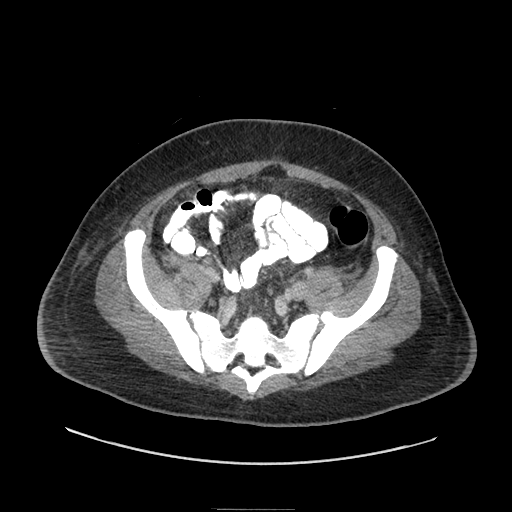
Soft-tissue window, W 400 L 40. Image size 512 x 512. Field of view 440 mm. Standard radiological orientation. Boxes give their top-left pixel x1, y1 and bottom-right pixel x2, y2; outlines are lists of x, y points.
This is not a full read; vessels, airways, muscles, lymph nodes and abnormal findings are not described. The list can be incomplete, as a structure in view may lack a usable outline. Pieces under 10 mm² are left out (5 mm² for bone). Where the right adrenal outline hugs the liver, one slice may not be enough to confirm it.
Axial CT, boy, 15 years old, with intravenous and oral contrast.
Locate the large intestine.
Outline [340, 202, 349, 204, 359, 210, 364, 211, 369, 218, 369, 235, 364, 242, 356, 247, 345, 247, 341, 245, 334, 230, 327, 220, 326, 212, 328, 208].
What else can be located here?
- Small intestine: outline [202, 186, 212, 193, 225, 190, 233, 194, 273, 194, 319, 221, 326, 231, 326, 243, 303, 262, 287, 257, 274, 262, 246, 292, 239, 296, 231, 295, 222, 289, 218, 266, 212, 257, 181, 255, 162, 236, 176, 209]
- Skeleton: outline [137, 229, 145, 234, 141, 252, 142, 271, 152, 297, 163, 308, 185, 310, 186, 320, 196, 334, 190, 317, 192, 312, 214, 317, 222, 335, 228, 339, 250, 317, 263, 321, 267, 330, 279, 339, 287, 334, 293, 322, 308, 314, 320, 316, 330, 311, 337, 317, 349, 317, 371, 293, 378, 272, 377, 249, 385, 246, 397, 255, 384, 302, 338, 342, 322, 365, 308, 375, 304, 371, 305, 364, 296, 372, 272, 374, 262, 380, 254, 392, 250, 392, 245, 380, 232, 370, 239, 366, 254, 376, 266, 366, 280, 368, 277, 358, 266, 352, 261, 365, 251, 365, 246, 363, 244, 354, 238, 352, 222, 371, 214, 371, 203, 358, 202, 372, 190, 366, 165, 326, 143, 306, 127, 282, 124, 242, 126, 235] with a hole [318, 317, 325, 325, 313, 341, 308, 357, 309, 340]
- Outer skin contour: outline [235, 118, 291, 120, 339, 130, 370, 147, 405, 179, 433, 224, 451, 281, 475, 333, 475, 362, 460, 384, 425, 401, 365, 419, 307, 427, 261, 427, 144, 409, 81, 385, 48, 364, 40, 350, 36, 332, 40, 300, 80, 222, 97, 197, 122, 171, 161, 143, 192, 128]